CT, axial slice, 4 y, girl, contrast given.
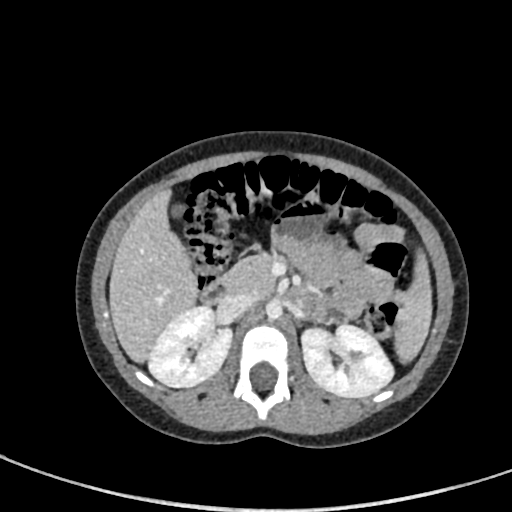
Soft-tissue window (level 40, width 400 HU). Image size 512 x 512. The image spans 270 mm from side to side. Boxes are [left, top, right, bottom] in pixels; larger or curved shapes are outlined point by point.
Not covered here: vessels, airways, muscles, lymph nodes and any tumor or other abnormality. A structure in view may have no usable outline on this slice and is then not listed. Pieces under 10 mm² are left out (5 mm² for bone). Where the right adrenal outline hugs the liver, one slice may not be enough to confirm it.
Anatomy:
| Label | Position |
|---|---|
| Spinal canal | [250, 362, 277, 390] |
| Liver | outline 165,190 171,192 166,204 167,227 178,239 191,265 196,299 164,325 145,360 137,362 123,348 114,327 110,308 111,274 118,248 131,222 150,199 |
| Gallbladder | [170, 203, 183, 218] |
| Spleen | outline 420,245 425,252 428,268 431,304 430,323 427,335 419,351 408,364 403,365 395,347 395,322 412,284 416,249 |
| Pancreas | [223, 254, 274, 294] |
| Duodenum | [199, 278, 231, 304] |
| Small intestine | outline 286,188 300,192 304,201 322,206 345,227 350,226 355,218 367,216 385,226 396,225 405,230 408,253 395,285 405,293 400,304 385,299 368,305 354,319 321,323 285,299 290,288 302,283 303,275 284,253 272,246 272,222 265,218 263,211 272,206 274,195 |
| Large intestine | outline 268,154 282,154 320,164 382,192 395,205 396,221 386,224 371,215 359,214 345,225 323,204 306,200 298,189 287,186 271,196 269,207 232,221 239,235 233,259 219,276 198,290 198,279 182,234 185,197 190,181 214,168; [364, 301, 397, 340] |
| Right kidney | outline 200,306 213,310 214,324 218,329 230,328 232,331 225,360 214,374 194,386 165,385 148,368 152,348 173,319 191,308 |
| Left kidney | outline 345,324 356,326 371,335 392,367 393,376 390,381 371,395 336,395 315,382 306,369 302,333 310,328 324,327 334,336 336,329 |
| Skeleton | [136, 372, 152, 385]; outline 261,326 274,328 285,339 287,349 285,356 287,365 286,377 289,392 289,398 284,397 280,402 270,407 263,419 249,402 242,399 240,395 238,397 234,395 240,379 244,338 250,330 with a hole 262,359 270,362 279,372 274,388 275,392 264,402 251,391 248,376 250,367; [374, 391, 392, 401] |
| Outer skin contour | outline 251,130 315,133 349,142 376,154 403,172 426,194 455,235 465,263 469,292 467,326 461,349 436,393 413,416 386,433 332,448 301,447 265,437 219,445 181,441 156,431 129,412 102,382 86,355 76,316 76,272 84,239 102,207 132,177 166,154 204,138 |